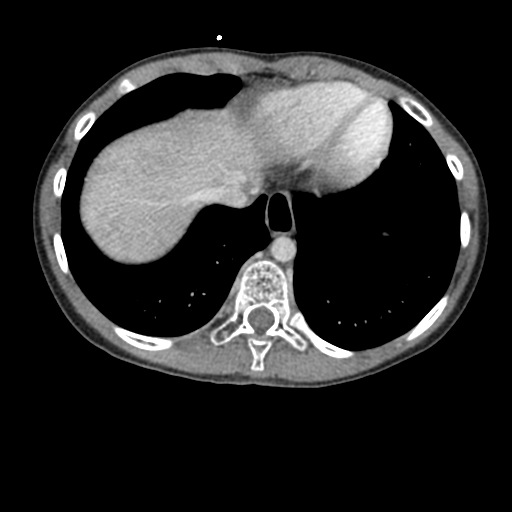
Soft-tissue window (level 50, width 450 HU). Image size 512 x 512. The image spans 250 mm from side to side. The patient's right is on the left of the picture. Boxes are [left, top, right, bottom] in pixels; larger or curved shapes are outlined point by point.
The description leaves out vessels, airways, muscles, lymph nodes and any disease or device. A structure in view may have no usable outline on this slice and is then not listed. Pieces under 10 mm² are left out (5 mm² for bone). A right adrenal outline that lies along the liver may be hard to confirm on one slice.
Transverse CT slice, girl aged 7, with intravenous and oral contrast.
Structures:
[{"structure": "right lung", "location": ["outline 175,72 198,75 228,73 239,77 242,87 221,107 187,108 125,133 107,144 93,159 83,179 79,216 87,234 110,259 123,264 145,264 169,252 203,208 213,204 242,208 261,194 275,193 281,196 281,228 273,233 264,249 244,262 225,301 208,322 189,333 170,337 144,335 121,327 88,300 68,266 61,236 60,202 76,148 97,118 123,95"]},
{"structure": "liver", "location": ["outline 232,100 239,107 266,170 265,184 256,197 245,206 215,202 203,204 176,243 155,259 123,262 107,255 87,232 80,211 84,180 95,157 111,143 137,130 192,109 220,110"]},
{"structure": "vertebral canal", "location": ["outline 257,307 264,307 272,313 273,321 268,327 257,328 250,323 249,314 252,309"]},
{"structure": "heart", "location": ["outline 322,81 350,82 379,96 386,102 391,117 390,140 379,165 353,187 331,195 312,193 301,184 275,152 261,121 263,108 279,95 299,85"]},
{"structure": "esophagus", "location": ["outline 279,191 282,191 287,195 290,204 294,227 293,230 289,233 274,233 269,228 267,223 267,208 269,196 272,193"]},
{"structure": "left lung", "location": ["outline 392,102 427,131 455,181 459,206 459,251 446,290 415,325 380,345 359,350 345,349 318,335 296,303 294,260 297,242 292,200 298,193 322,198 344,192 377,170 388,155 392,140"]},
{"structure": "bone", "location": ["[53, 168, 65, 195]", "[54, 234, 67, 271]", "[75, 113, 94, 139]", "outline 116,328 120,328 142,336 167,340 170,343 170,345 167,348 159,350 146,350 138,348 121,338 116,332", "[120, 79, 134, 91]", "outline 259,261 274,263 285,276 289,308 285,323 305,340 305,347 302,351 296,349 282,336 266,333 275,319 273,312 264,305 253,308 247,315 247,321 253,329 252,333 241,333 221,344 214,345 210,340 209,333 227,322 233,315 232,311 240,290 238,282 243,276 243,268", "outline 251,340 265,340 270,343 268,349 261,360 263,363 263,368 261,370 256,370 252,368 253,354 249,346", "outline 297,313 301,315 307,328 316,336 338,348 348,351 350,354 345,357 337,358 330,356 320,350 304,330 290,324 291,319", "outline 402,98 412,100 419,104 428,113 432,122 427,126 411,115 404,108 401,102", "outline 443,298 446,298 446,304 433,323 419,335 417,335 414,338 408,339 408,336 422,319", "[446, 155, 463, 179]", "[460, 213, 470, 245]"]},
{"structure": "body surface (skin)", "location": ["outline 212,46 254,52 327,52 372,64 419,91 464,138 477,161 485,187 487,245 481,272 467,304 453,325 431,346 381,371 335,385 314,388 237,385 183,378 126,362 94,345 68,320 46,281 33,235 34,193 50,149 76,110 121,70 157,54"]}]